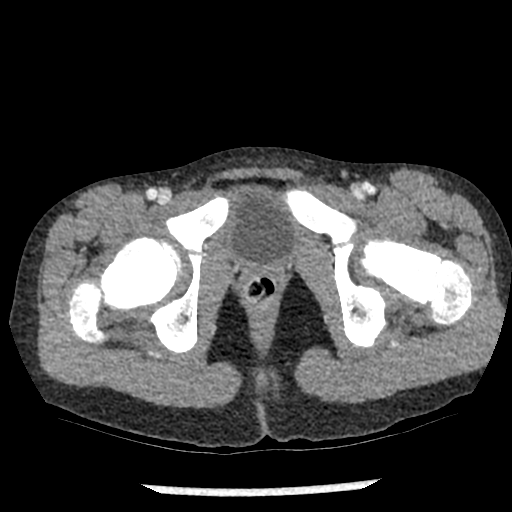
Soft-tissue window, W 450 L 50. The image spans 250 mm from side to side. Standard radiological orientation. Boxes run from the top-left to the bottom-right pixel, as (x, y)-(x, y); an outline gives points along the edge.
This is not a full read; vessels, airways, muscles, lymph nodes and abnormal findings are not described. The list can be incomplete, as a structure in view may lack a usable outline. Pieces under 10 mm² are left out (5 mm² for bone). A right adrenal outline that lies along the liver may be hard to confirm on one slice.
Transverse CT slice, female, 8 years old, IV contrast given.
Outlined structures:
The right proximal femur is at outline (139, 237) (160, 238) (175, 247) (182, 259) (175, 284) (162, 300) (131, 309) (112, 309) (102, 299) (95, 325) (105, 334) (105, 340) (100, 344) (82, 340) (75, 334) (69, 314) (70, 299) (75, 288) (83, 281) (97, 283) (118, 251). The urinary bladder is at outline (243, 184) (275, 188) (285, 199) (293, 222) (295, 246) (289, 258) (279, 265) (251, 267) (232, 258) (225, 247) (224, 227) (229, 217) (229, 193). The rectum is at outline (266, 277) (275, 280) (278, 285) (278, 294) (276, 299) (271, 304) (265, 307) (259, 307) (252, 304) (248, 300) (244, 291) (244, 285) (251, 278). The uterus and cervix are at (245, 269)-(279, 277). Left proximal femur: outline (373, 238) (391, 239) (459, 264) (471, 283) (471, 305) (467, 312) (453, 324) (436, 322) (427, 305) (414, 301) (365, 272) (360, 265) (360, 254) (366, 242). Other bones at outline (216, 197) (227, 200) (228, 211) (224, 222) (203, 240) (201, 251) (197, 253) (201, 254) (202, 260) (196, 309) (197, 339) (188, 350) (175, 352) (161, 342) (150, 318) (157, 309) (185, 294) (193, 277) (189, 254) (197, 253) (185, 248) (170, 233) (166, 221) (190, 212); outline (294, 190) (311, 194) (355, 224) (355, 230) (349, 238) (349, 242) (353, 244) (347, 260) (349, 278) (356, 286) (377, 290) (385, 304) (385, 324) (370, 346) (358, 346) (345, 334) (334, 278) (334, 249) (337, 245) (329, 234) (315, 232) (295, 218) (286, 201) (287, 193). Skin surface: outline (255, 146) (289, 148) (348, 162) (433, 166) (463, 177) (484, 194) (510, 231) (510, 301) (489, 359) (475, 384) (434, 412) (370, 435) (319, 442) (265, 441) (244, 447) (198, 447) (147, 438) (94, 423) (52, 404) (28, 371) (11, 324) (20, 260) (39, 219) (59, 200) (94, 182) (172, 168) (224, 150).